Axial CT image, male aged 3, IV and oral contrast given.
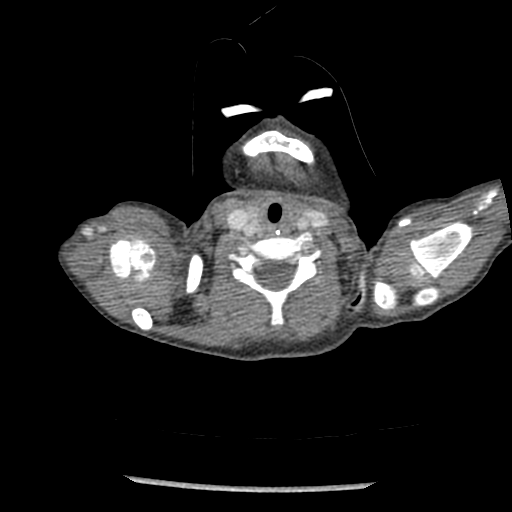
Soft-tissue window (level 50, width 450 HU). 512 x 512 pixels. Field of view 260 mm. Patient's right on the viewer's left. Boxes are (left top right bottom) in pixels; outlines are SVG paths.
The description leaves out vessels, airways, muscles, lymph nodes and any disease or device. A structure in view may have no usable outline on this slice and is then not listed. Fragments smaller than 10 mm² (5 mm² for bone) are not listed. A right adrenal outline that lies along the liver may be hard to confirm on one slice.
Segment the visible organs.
Spinal canal: outline M268 262H282L288 264L291 267L292 276L289 283L285 287L280 289H273L262 285L258 281L256 277V270L261 265Z
Esophagus: (265 223 287 236)
Skeleton: outline M120 240L129 242L131 247L137 240H141L155 252V259L150 270L151 274L143 281H138L135 277L142 271L140 269H136L132 265L130 267L129 273L125 277L117 275L114 271L110 257V250L111 247Z; (132 308 151 329); outline M195 255L201 261L202 271L199 283L193 291L189 292L187 290L189 266L191 259Z; outline M318 250L319 255L312 261L316 270L315 273L295 289L289 290L286 293L280 309L282 318V323L280 324L272 323L273 308L265 294L261 291L251 288L233 275V271L235 269L243 268L240 263L231 258L230 255L232 254L237 258L251 255L254 258V261L251 268L249 270H245L244 274L251 276L253 281L262 289L280 291L288 288L295 277L299 261L294 259L298 256V254L300 257L310 256Z; outline M268 131H276L287 138H294L299 140L306 145L311 152V160H300L286 152L273 150L258 152L254 156L249 155L244 149L246 144L256 136Z; outline M306 232L309 234L308 236L311 239L304 240L298 250L279 259L268 257L254 250L251 247L261 240L270 238H289L294 240Z; outline M380 282L386 284L389 287L394 297L393 298L395 302L392 307L383 308L375 300L376 286Z; outline M455 223L465 225L470 231V238L461 252L435 277L425 271L421 279L417 278L410 270L412 263L415 262L418 265L420 263L412 251L411 242L413 240H420Z; (416 288 437 304)
Outer skin contour: outline M268 118L287 120L325 146L345 188L355 225L365 238L378 236L390 220L410 204L491 183L500 189L510 210V246L471 290L431 315L360 330L336 347L310 356L240 360L210 355L133 333L99 313L62 267L60 251L72 232L90 218L125 202L148 203L183 219L196 217L222 189V162L227 150L250 127Z